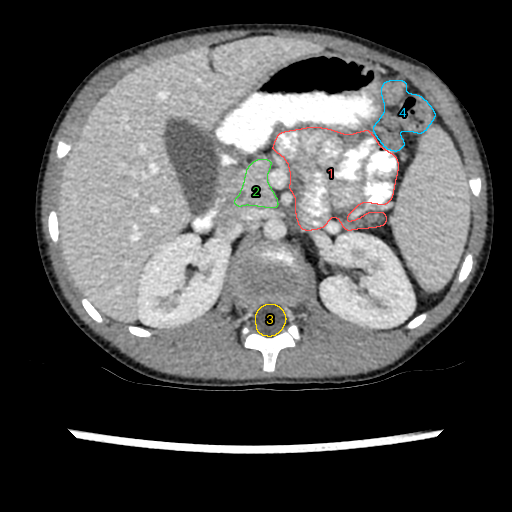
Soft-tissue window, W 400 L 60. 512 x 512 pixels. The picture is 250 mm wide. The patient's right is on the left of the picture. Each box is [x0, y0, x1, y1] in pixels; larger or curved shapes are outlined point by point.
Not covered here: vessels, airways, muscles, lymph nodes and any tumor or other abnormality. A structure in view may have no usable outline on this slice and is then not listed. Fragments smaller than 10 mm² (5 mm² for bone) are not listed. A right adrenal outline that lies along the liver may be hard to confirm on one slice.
CT, axial slice, boy, 8 years old, IV contrast given.
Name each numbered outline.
1: small intestine
2: pancreas
3: spinal canal
4: large intestine
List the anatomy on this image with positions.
- Liver: outline 256,37 296,38 321,45 324,49 293,57 266,73 220,116 210,130 180,116 165,119 162,142 189,220 143,260 134,290 135,319 125,322 109,316 95,306 75,283 66,262 60,225 64,168 89,112 118,81 137,68 184,52
- Right kidney: outline 188,233 198,235 202,245 210,238 222,238 230,244 219,295 206,312 187,323 165,328 145,325 137,315 137,291 142,269 162,246
- Gallbladder: outline 171,118 195,124 210,137 213,144 215,154 213,195 207,209 197,215 190,212 165,145 164,127
- Duodenum: outline 219,152 228,154 242,163 243,174 241,183 238,192 226,206 212,228 206,233 199,233 193,229 191,224 194,217 207,212 214,199 217,181 216,157
- Stomach: outline 326,53 363,60 378,72 382,109 370,126 351,132 318,125 283,129 275,134 267,149 245,159 216,150 213,130 225,113 258,82 296,58
- Pancreas: [234, 159, 278, 207]
- Spinal canal: [255, 304, 286, 336]
- Small intestine: outline 306,127 327,128 344,134 368,130 384,149 396,157 398,170 391,199 385,204 363,202 347,217 350,221 368,212 383,212 386,216 383,225 347,230 337,218 332,217 317,229 300,227 295,213 295,198 289,188 288,164 272,147 279,133
- Left kidney: outline 350,232 379,238 403,266 416,298 416,307 402,324 386,329 365,327 338,317 322,302 319,285 329,276 343,276 354,288 361,287 358,280 361,269 337,265 330,258 337,236
- Large intestine: outline 389,80 404,81 406,90 409,93 421,96 435,113 433,120 423,132 402,131 400,134 404,145 396,151 383,146 373,131 373,126 384,111 381,87 384,82
- Spleen: outline 433,125 447,133 461,162 470,201 470,220 465,244 452,275 441,289 428,294 416,281 398,247 392,220 398,193 419,142
- Skeleton: [48, 213, 58, 239]; [57, 142, 69, 156]; [82, 300, 101, 321]; [130, 327, 148, 336]; outline 292,326 296,328 298,334 293,345 280,350 277,354 273,369 267,371 264,368 264,360 262,354 258,350 246,346 245,341 247,337 251,334 258,334 266,338 271,338 285,332; [270, 252, 291, 262]; [410, 315, 424, 327]; [459, 256, 471, 280]; [470, 179, 480, 194]
- Outer skin contour: outline 241,23 319,26 353,34 401,52 424,65 448,88 479,136 489,167 493,195 493,228 485,268 455,318 412,358 384,375 347,383 219,388 152,379 126,367 90,339 66,312 47,277 36,235 37,181 52,127 77,86 99,64 138,44 183,30